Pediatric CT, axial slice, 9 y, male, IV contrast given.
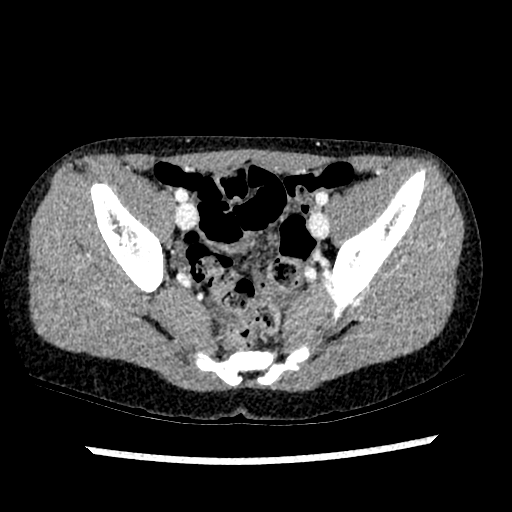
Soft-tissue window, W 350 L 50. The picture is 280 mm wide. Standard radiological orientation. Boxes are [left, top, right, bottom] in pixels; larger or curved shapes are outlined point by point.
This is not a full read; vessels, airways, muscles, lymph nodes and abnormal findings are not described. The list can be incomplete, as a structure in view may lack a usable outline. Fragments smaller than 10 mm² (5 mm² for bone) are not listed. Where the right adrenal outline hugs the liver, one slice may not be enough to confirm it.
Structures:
Large intestine: outline 157,160 167,160 177,164 185,171 200,172 202,174 202,178 198,188 195,191 191,191 183,187 169,186 158,181 151,173 152,166; outline 336,160 352,162 355,176 343,187 315,192 314,204 307,218 308,231 316,241 315,250 303,266 298,288 291,292 279,288 274,291 280,317 277,333 262,333 248,316 218,323 202,289 191,284 180,249 181,234 185,230 195,230 210,247 230,255 240,273 263,280 277,249 278,222 290,199 282,177 289,173 320,170. Small intestine at outline 246,164 263,166 275,174 287,195 287,205 279,218 267,230 255,236 244,253 238,255 213,247 201,235 198,230 196,195 209,172. The rectum is at outline 242,318 251,320 256,326 258,336 255,344 250,347 243,347 234,350 224,349 220,342 220,334 222,330 227,325. Skeleton at outline 95,183 107,185 127,211 159,240 163,275 154,290 145,291 134,283 117,262 102,237 90,192; outline 240,351 268,352 273,357 271,363 263,369 238,370 236,374 241,378 241,380 235,385 230,385 225,382 214,371 202,370 198,367 196,362 199,353 206,355 214,362 221,363 228,360 233,354; outline 304,346 308,351 308,355 305,359 296,363 298,367 296,370 284,370 270,384 262,384 257,380 258,378 263,377 274,364 284,364 288,357 294,351; outline 422,170 424,186 408,228 368,284 354,297 346,299 336,287 332,276 342,244 369,227 388,207 400,188. The outer skin contour is at outline 130,136 291,136 365,140 414,146 436,155 461,182 473,209 481,242 481,293 475,318 462,346 439,374 405,393 362,409 296,421 166,417 38,379 20,354 1,298 1,244 27,192 51,164 85,144.